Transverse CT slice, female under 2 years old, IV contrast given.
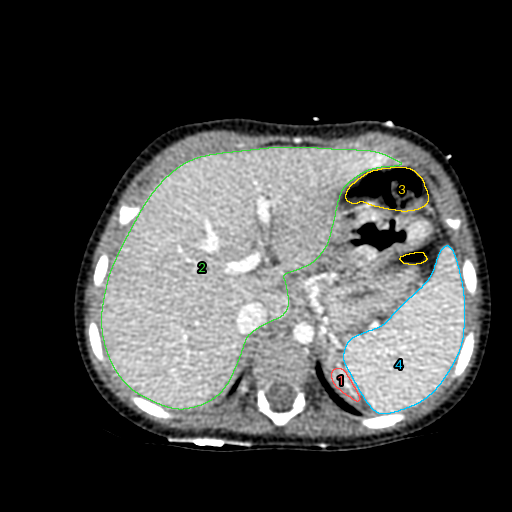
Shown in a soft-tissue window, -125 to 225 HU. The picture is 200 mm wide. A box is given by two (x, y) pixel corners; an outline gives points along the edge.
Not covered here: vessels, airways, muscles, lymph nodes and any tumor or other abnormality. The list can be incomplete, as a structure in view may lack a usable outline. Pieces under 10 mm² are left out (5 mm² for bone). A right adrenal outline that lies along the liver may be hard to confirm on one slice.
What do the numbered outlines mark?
1: left kidney
2: liver
3: large intestine
4: spleen
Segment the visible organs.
Spinal canal: (268, 383)-(294, 409)
Liver: outline (268, 147) (370, 150) (385, 154) (401, 164) (369, 169) (343, 188) (327, 245) (313, 262) (283, 276) (288, 295) (286, 311) (248, 335) (233, 373) (218, 395) (201, 405) (183, 409) (156, 403) (132, 390) (121, 379) (104, 345) (101, 311) (112, 265) (143, 205) (173, 170) (200, 156)
Spleen: outline (446, 245) (455, 255) (464, 295) (464, 328) (459, 352) (441, 383) (426, 398) (398, 411) (378, 413) (366, 402) (344, 363) (345, 346) (352, 337) (383, 324) (420, 288) (430, 276) (440, 250)
Stomach: outline (370, 207) (382, 208) (393, 214) (421, 215) (431, 225) (431, 236) (425, 244) (389, 259) (418, 271) (417, 281) (409, 292) (363, 326) (336, 332) (328, 324) (325, 294) (357, 271) (339, 261) (334, 251) (334, 239) (347, 221)
Large intestine: outline (390, 167) (410, 168) (422, 178) (428, 194) (428, 201) (424, 206) (414, 210) (401, 211) (374, 206) (362, 201) (351, 203) (346, 200) (347, 189) (358, 178) (372, 170); (399, 252)-(427, 264)
Left kidney: (331, 368)-(360, 401)
Bones: (89, 323)-(102, 359); (94, 255)-(108, 285); (119, 206)-(139, 224); (133, 397)-(169, 417); outline (263, 388) (266, 388) (263, 395) (269, 405) (269, 409) (274, 413) (286, 413) (291, 411) (293, 409) (295, 399) (297, 397) (295, 393) (300, 391) (303, 395) (304, 405) (300, 411) (292, 416) (285, 423) (279, 425) (260, 410) (258, 405) (258, 390); (363, 414)-(403, 428); (450, 220)-(458, 227); (455, 334)-(473, 375); (463, 261)-(476, 292)
Skin surface: outline (229, 117) (280, 123) (378, 120) (396, 124) (432, 141) (455, 169) (473, 210) (487, 259) (492, 299) (490, 331) (481, 366) (467, 393) (449, 412) (415, 437) (341, 452) (234, 451) (216, 438) (198, 438) (186, 447) (174, 447) (118, 414) (91, 382) (76, 342) (73, 298) (86, 243) (110, 194) (134, 158) (163, 132) (182, 124)